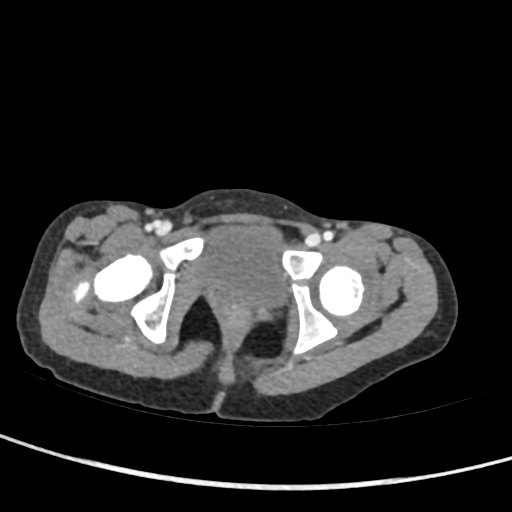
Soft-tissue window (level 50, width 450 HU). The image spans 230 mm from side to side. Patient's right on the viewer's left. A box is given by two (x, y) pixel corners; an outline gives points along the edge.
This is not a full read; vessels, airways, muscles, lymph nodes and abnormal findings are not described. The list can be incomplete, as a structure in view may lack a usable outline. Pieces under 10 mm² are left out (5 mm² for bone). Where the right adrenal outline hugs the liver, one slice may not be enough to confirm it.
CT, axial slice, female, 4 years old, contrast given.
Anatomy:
| Label | Position |
|---|---|
| Right proximal femur | outline (131, 253) (142, 256) (153, 270) (149, 283) (141, 292) (123, 301) (104, 301) (97, 298) (94, 291) (90, 289) (79, 302) (74, 303) (72, 292) (79, 281) (89, 281) (103, 268) (122, 256) |
| Urinary bladder | outline (236, 225) (267, 225) (279, 233) (280, 265) (286, 279) (286, 291) (281, 303) (268, 305) (218, 283) (201, 272) (199, 260) (209, 232) (220, 226) |
| Rectum | outline (230, 300) (238, 300) (242, 302) (245, 304) (250, 312) (250, 317) (248, 321) (238, 330) (230, 329) (225, 324) (222, 317) (222, 307) |
| Left femoral head | outline (335, 266) (346, 266) (352, 268) (357, 272) (362, 282) (363, 294) (361, 302) (354, 312) (346, 315) (338, 315) (327, 310) (322, 304) (319, 295) (319, 285) (322, 277) |
| Other bones | outline (166, 273) (172, 273) (175, 276) (173, 279) (174, 292) (166, 321) (165, 339) (160, 343) (155, 343) (142, 332) (131, 314) (131, 311) (137, 303) (152, 294) (157, 293) (162, 288) (164, 275); outline (196, 237) (201, 238) (203, 240) (200, 253) (191, 260) (182, 259) (173, 270) (167, 267) (160, 256) (160, 252) (182, 241); outline (287, 250) (317, 252) (322, 256) (322, 259) (310, 277) (293, 279) (282, 263) (284, 252); outline (293, 284) (306, 286) (308, 288) (309, 297) (313, 308) (326, 318) (337, 330) (333, 337) (301, 353) (294, 352) (298, 341) (300, 322) (298, 305) (292, 289) |
| Outer skin contour | outline (232, 188) (266, 192) (322, 216) (379, 222) (421, 237) (443, 260) (455, 289) (457, 315) (446, 343) (430, 357) (383, 379) (319, 418) (279, 426) (163, 411) (109, 399) (61, 381) (29, 357) (17, 330) (18, 301) (38, 243) (61, 213) (77, 204) (96, 200) (170, 206) (203, 192) |